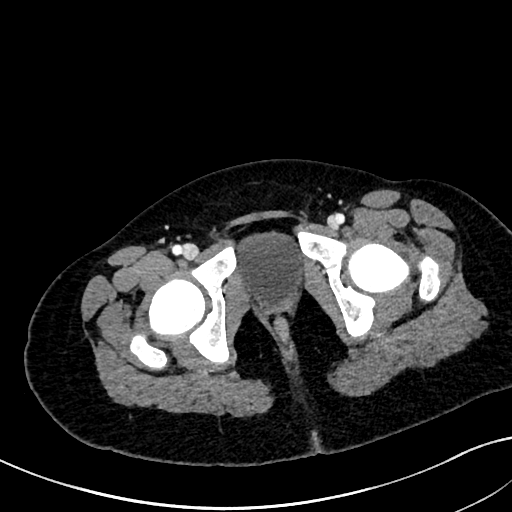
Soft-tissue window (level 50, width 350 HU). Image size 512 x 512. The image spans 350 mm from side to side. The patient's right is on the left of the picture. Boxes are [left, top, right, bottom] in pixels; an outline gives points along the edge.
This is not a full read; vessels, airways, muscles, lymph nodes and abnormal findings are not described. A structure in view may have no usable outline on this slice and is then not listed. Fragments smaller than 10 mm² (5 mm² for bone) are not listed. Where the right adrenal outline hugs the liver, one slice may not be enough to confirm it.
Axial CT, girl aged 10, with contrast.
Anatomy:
| Structure | Location |
|---|---|
| Bladder | outline 264,232 284,233 292,237 299,248 303,263 303,278 295,294 285,304 267,309 259,307 253,300 236,252 242,239; area 18.9 cm² |
| Rectum | [273, 316, 288, 344]; area 1.6 cm² |
| Upper right femur | [130, 335, 166, 366]; [149, 280, 204, 334]; area 14.8 cm² |
| Upper left femur | [349, 243, 409, 292]; [419, 256, 439, 300]; area 14.1 cm² |
| Remaining bones | outline 227,247 232,248 236,262 233,271 222,280 219,286 225,303 225,337 228,357 223,362 214,362 200,353 189,337 204,322 212,310 212,299 207,289 193,276 192,271; outline 301,231 328,237 345,245 345,253 341,258 339,269 339,278 342,285 345,288 349,286 354,291 369,296 374,301 371,325 361,335 353,336 348,332 340,306 330,286 327,268 318,259 311,258 302,251 298,237 |
| Body surface (skin) | outline 278,158 347,166 390,180 443,182 467,193 509,226 511,388 476,399 420,427 354,451 315,455 248,469 149,463 94,449 72,437 37,400 24,370 28,325 45,290 67,266 108,240 138,214 177,188 230,166 |